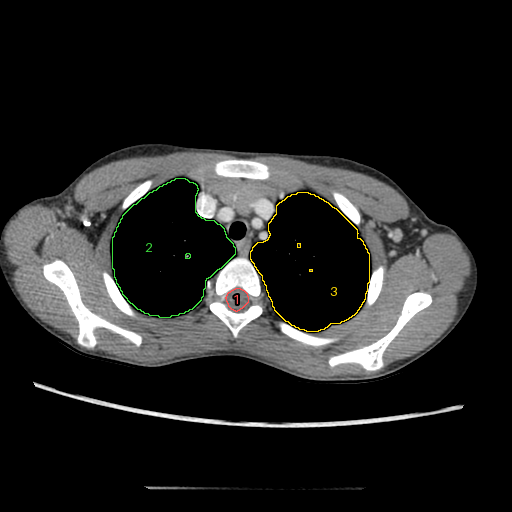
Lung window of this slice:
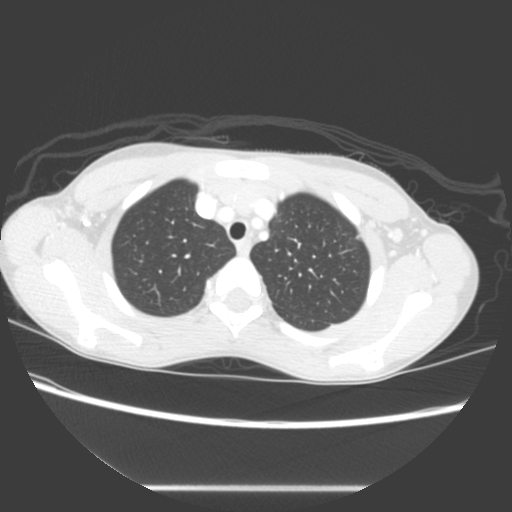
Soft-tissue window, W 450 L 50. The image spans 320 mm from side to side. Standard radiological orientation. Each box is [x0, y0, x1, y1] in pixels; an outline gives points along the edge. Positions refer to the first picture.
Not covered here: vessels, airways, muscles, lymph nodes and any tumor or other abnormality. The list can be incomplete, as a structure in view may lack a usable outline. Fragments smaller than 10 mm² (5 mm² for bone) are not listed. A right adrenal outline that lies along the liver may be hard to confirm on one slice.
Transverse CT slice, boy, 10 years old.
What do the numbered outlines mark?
1: spinal canal
2: right lung
3: left lung
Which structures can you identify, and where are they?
- Right lung: outline 175,178 185,178 197,185 195,211 224,228 235,247 235,254 206,279 203,296 192,309 170,317 159,317 137,309 122,294 112,268 112,237 122,215 133,204
- Spinal canal: [225, 288, 248, 311]
- Esophagus: [237, 238, 250, 256]
- Left lung: outline 297,192 314,194 336,208 357,229 357,237 369,253 369,282 361,306 348,319 331,323 318,331 299,329 274,310 262,276 250,259 252,247 266,240 270,234 268,223 276,213 276,205
- Skeleton: outline 56,260 63,262 69,268 76,281 82,303 93,314 115,326 133,332 141,338 141,342 137,345 125,336 109,328 96,326 92,330 96,341 95,344 93,346 88,346 80,343 78,341 79,323 65,294 57,285 49,281 43,273 43,267; outline 105,273 112,279 119,293 128,305 132,313 131,315 123,312 113,302 105,285 103,276; outline 148,181 150,182 148,189 126,207 124,207 123,204 125,199 137,187; outline 214,302 219,302 223,304 228,310 234,313 243,313 253,305 259,306 262,311 257,317 250,320 243,326 235,336 231,329 210,309 210,304; [216, 160, 268, 179]; [216, 258, 260, 296]; outline 282,324 285,324 309,336 332,340 327,343 316,346 307,344 286,334 282,330; outline 416,292 428,294 431,297 431,303 414,314 387,345 382,353 382,365 379,368 367,370 361,364 356,362 339,363 333,366 330,365 329,361 331,358 371,345 387,335 395,326 401,315 403,305 407,297; outline 335,193 342,195 356,209 359,214 358,223 354,222 340,208 335,200; [368, 267, 383, 304]
- Outer skin contour: outline 141,144 333,156 369,166 393,181 427,216 452,230 465,244 476,268 471,301 453,328 421,356 387,377 360,383 309,381 233,355 199,357 160,367 141,368 78,353 45,329 21,305 1,276 1,227 30,202 63,190 104,156